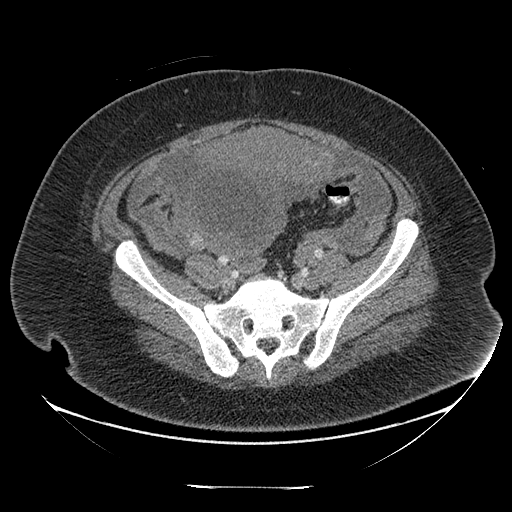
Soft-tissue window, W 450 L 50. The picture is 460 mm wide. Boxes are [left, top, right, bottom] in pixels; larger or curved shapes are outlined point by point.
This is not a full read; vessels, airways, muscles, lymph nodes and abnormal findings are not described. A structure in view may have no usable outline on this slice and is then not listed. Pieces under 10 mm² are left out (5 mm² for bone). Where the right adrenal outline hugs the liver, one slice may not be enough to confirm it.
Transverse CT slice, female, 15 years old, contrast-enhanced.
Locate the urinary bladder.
Outline 213,164 247,174 264,184 274,211 272,228 264,238 245,245 232,245 208,236 197,226 187,207 188,189 193,177.
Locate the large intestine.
Outline 326,183 348,185 352,191 351,202 348,205 341,208 334,216 328,215 331,203 325,197 324,194 324,185.
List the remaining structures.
- Bones: outline 403,219 411,220 418,227 410,250 394,272 345,317 330,354 315,367 305,363 315,347 318,329 315,327 304,336 295,354 281,357 273,365 269,378 264,364 256,356 243,355 234,341 213,325 213,331 224,341 238,364 231,375 214,372 206,362 196,334 178,312 116,262 117,248 121,243 131,241 162,287 203,312 207,304 227,302 246,283 273,285 303,298 318,300 323,297 329,301 359,286 378,268 390,249 398,223 with a hole 287,314 295,319 289,331 281,327 281,318 with a hole 248,318 254,322 251,333 242,327 with a hole 269,335 279,339 280,346 267,356 256,346 256,341
- Skin surface: outline 272,68 316,70 358,82 403,106 443,144 479,200 493,234 495,260 485,290 500,316 501,325 492,354 481,373 467,385 447,389 357,425 318,433 285,436 282,436 289,434 273,433 280,436 273,437 216,435 178,429 128,413 77,384 68,373 67,358 62,348 57,345 40,348 19,327 11,302 10,273 30,205 51,162 71,134 91,115 124,94 188,72